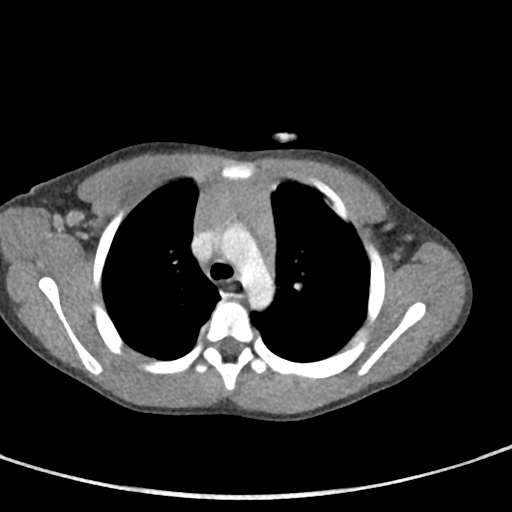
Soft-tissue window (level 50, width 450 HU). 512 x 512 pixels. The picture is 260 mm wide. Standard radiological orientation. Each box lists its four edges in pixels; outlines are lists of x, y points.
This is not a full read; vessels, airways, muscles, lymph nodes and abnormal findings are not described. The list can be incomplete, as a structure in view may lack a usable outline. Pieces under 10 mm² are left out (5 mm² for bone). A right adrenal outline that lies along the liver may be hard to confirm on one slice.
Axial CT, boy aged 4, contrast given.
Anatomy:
Right lung: outline (175, 183) (188, 183) (196, 190) (186, 250) (216, 288) (219, 297) (199, 326) (192, 347) (178, 357) (161, 359) (135, 349) (124, 340) (108, 311) (102, 278) (110, 248) (124, 221) (152, 193)
Thymus: outline (251, 178) (265, 178) (271, 181) (268, 201) (275, 237) (273, 275) (264, 261) (254, 235) (242, 219) (233, 217) (221, 229) (210, 229) (201, 233) (195, 231) (195, 217) (202, 185) (215, 180) (244, 181)
Esophagus: outline (234, 278) (239, 278) (243, 283) (246, 294) (242, 298) (226, 297) (220, 291) (218, 285) (220, 282)
Vertebral canal: left=219, top=336, right=241, bottom=358
Left lung: outline (285, 185) (301, 188) (315, 196) (353, 232) (368, 271) (367, 301) (361, 322) (335, 351) (310, 361) (295, 361) (275, 353) (253, 320) (254, 314) (263, 314) (270, 308) (282, 289) (278, 281) (278, 267) (284, 226) (276, 203) (276, 192) with a hole (300, 278) (306, 284) (303, 294) (289, 286)
Bone: outline (44, 277) (52, 279) (55, 283) (58, 289) (59, 303) (63, 316) (77, 340) (101, 367) (101, 371) (99, 373) (93, 373) (84, 365) (53, 304) (39, 287) (39, 281); outline (120, 214) (121, 216) (119, 222) (109, 244) (101, 268) (99, 280) (96, 285) (94, 282) (94, 261) (100, 240) (107, 227); outline (95, 306) (100, 307) (105, 312) (113, 325) (121, 341) (119, 346) (119, 353) (113, 352) (107, 346) (100, 334) (96, 323) (96, 311) (94, 308); outline (198, 346) (200, 346) (200, 349) (196, 357) (186, 368) (181, 371) (172, 373) (155, 373) (146, 369) (145, 367) (157, 362) (170, 362) (177, 360) (190, 353); outline (211, 347) (217, 351) (223, 364) (236, 364) (242, 351) (246, 348) (249, 349) (252, 358) (240, 368) (235, 377) (233, 388) (228, 389) (226, 387) (222, 375) (215, 366) (210, 363) (204, 356) (204, 352); outline (223, 296) (226, 302) (234, 302) (242, 307) (245, 311) (247, 322) (252, 334) (251, 339) (248, 341) (241, 341) (230, 334) (227, 334) (215, 341) (212, 341) (208, 338) (207, 335) (210, 329) (212, 317) (219, 303) (222, 301); left=223, top=166, right=251, bottom=178; outline (258, 338) (260, 338) (265, 347) (274, 355) (284, 360) (300, 364) (318, 362) (331, 358) (350, 350) (360, 340) (364, 339) (364, 346) (357, 357) (341, 371) (326, 377) (313, 378) (295, 373) (283, 374) (273, 369) (267, 363) (265, 364) (265, 369) (263, 371) (259, 373) (257, 372) (252, 367) (252, 362) (254, 360) (262, 359) (255, 349) (255, 342); outline (316, 181) (327, 186) (340, 199) (345, 209) (345, 216) (341, 215) (336, 210) (335, 202) (316, 185) (314, 182); outline (418, 302) (422, 303) (425, 306) (425, 311) (423, 315) (404, 330) (365, 373) (361, 375) (359, 374) (358, 372) (362, 366) (397, 328) (409, 308); outline (370, 250) (373, 250) (379, 257) (384, 274) (383, 300) (379, 311) (373, 320) (369, 314) (372, 267) (372, 257)
Body surface (skin): outline (153, 141) (189, 142) (235, 151) (312, 149) (357, 162) (440, 230) (457, 248) (467, 266) (472, 286) (471, 306) (465, 323) (440, 353) (408, 377) (354, 403) (305, 419) (265, 421) (225, 415) (153, 414) (128, 409) (104, 397) (46, 362) (1, 323) (0, 205) (2, 201) (41, 182) (105, 154)